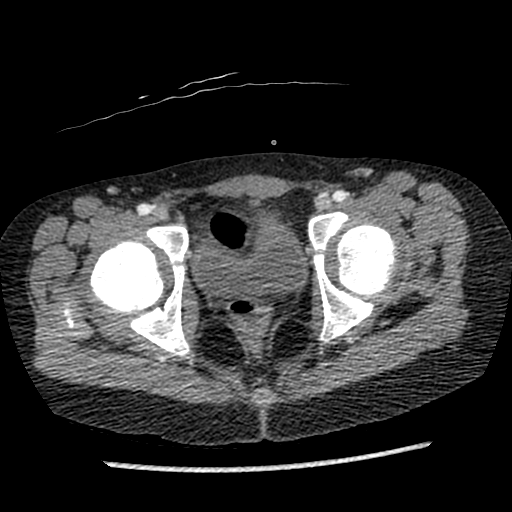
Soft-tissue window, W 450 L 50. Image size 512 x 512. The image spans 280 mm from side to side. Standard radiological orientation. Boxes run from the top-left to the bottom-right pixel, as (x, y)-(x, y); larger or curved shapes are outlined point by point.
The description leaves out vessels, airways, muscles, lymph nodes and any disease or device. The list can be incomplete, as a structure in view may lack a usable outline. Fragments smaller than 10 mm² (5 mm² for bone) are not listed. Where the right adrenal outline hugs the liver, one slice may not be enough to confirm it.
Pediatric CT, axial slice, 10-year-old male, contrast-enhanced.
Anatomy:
Right proximal femur: outline (126, 241) (142, 244) (153, 253) (163, 283) (161, 294) (153, 303) (133, 312) (117, 311) (109, 307) (95, 296) (90, 284) (92, 270) (100, 256) (107, 249)
Urinary bladder: outline (259, 214) (280, 220) (299, 240) (309, 271) (302, 294) (279, 300) (250, 296) (216, 298) (202, 293) (195, 285) (190, 268) (198, 240) (205, 238) (227, 251) (244, 253) (253, 243) (255, 220)
Large intestine: (207, 209)-(251, 250)
Rectum: (225, 299)-(273, 356)
Left femoral head: outline (357, 225) (372, 225) (385, 230) (395, 246) (389, 281) (381, 290) (373, 294) (351, 291) (341, 283) (338, 274) (340, 266) (337, 257) (338, 242) (346, 231)
Other bones: outline (172, 225) (184, 227) (188, 236) (188, 245) (183, 260) (174, 262) (176, 266) (180, 265) (184, 268) (180, 317) (182, 332) (189, 349) (181, 355) (165, 350) (137, 333) (130, 326) (132, 320) (157, 307) (162, 311) (174, 288) (172, 268) (174, 265) (167, 254) (146, 234) (151, 228); outline (334, 212) (342, 212) (346, 214) (348, 218) (340, 228) (329, 238) (326, 242) (325, 248) (321, 251) (316, 251) (309, 237) (308, 224) (310, 220) (316, 216); outline (315, 254) (323, 255) (325, 274) (338, 290) (372, 304) (371, 311) (365, 318) (340, 335) (326, 341) (320, 338) (324, 326) (324, 308) (314, 264)
Skin surface: outline (258, 152) (408, 160) (451, 170) (474, 183) (510, 227) (511, 239) (510, 298) (481, 374) (467, 387) (407, 414) (292, 443) (246, 443) (199, 449) (154, 437) (96, 430) (60, 417) (38, 390) (22, 359) (1, 298) (1, 231) (25, 207) (61, 190) (201, 158)